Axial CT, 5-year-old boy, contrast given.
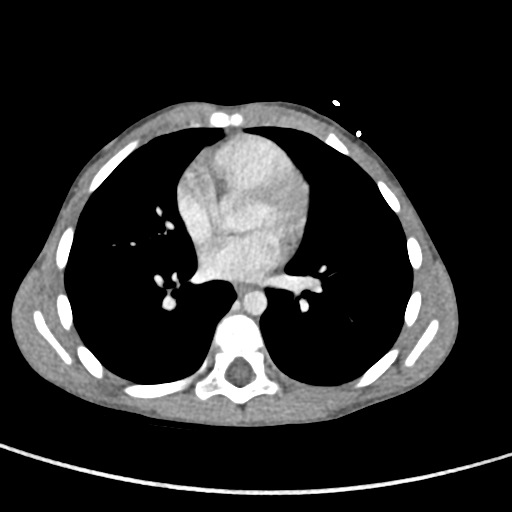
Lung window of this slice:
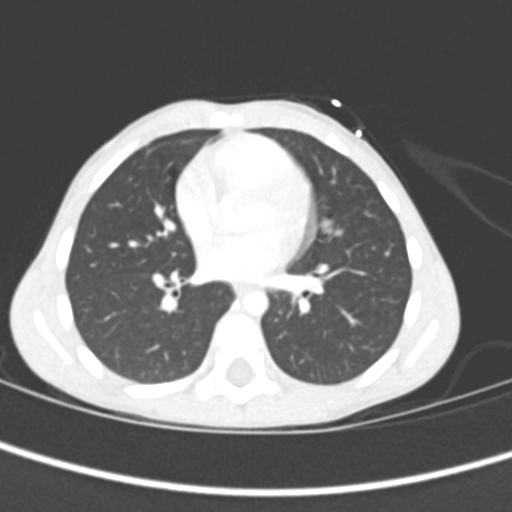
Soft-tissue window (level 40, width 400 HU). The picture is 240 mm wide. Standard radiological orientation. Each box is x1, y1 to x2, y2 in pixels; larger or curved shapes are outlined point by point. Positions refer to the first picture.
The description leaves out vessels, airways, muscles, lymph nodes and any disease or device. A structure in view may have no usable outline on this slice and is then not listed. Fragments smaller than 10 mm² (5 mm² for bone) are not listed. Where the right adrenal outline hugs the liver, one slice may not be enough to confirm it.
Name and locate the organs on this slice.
| Organ or tissue | Where |
|---|---|
| Right lung | outline [200, 129, 218, 130, 219, 136, 214, 141, 208, 140, 199, 149, 175, 183, 175, 207, 193, 249, 195, 268, 183, 280, 176, 269, 168, 279, 161, 273, 154, 273, 151, 279, 164, 292, 159, 308, 168, 313, 177, 309, 177, 294, 186, 286, 224, 282, 231, 287, 234, 297, 215, 323, 207, 350, 195, 370, 170, 381, 141, 383, 107, 367, 82, 338, 66, 288, 66, 269, 80, 217, 104, 181, 129, 156, 153, 140, 183, 130] with a hole [157, 203, 176, 225, 176, 229, 167, 236, 155, 233, 163, 230, 163, 224, 153, 211]; area 56.1 cm² |
| Heart | outline [240, 133, 258, 136, 276, 145, 308, 189, 303, 228, 293, 251, 279, 267, 256, 277, 229, 275, 204, 265, 198, 258, 178, 206, 178, 186, 190, 166, 222, 139]; area 31.5 cm² |
| Vertebral canal | outline [237, 357, 243, 358, 249, 364, 253, 371, 252, 379, 243, 387, 236, 387, 227, 378, 227, 368, 229, 364] |
| Esophagus | x1=238 y1=284 x2=251 y2=297 |
| Left lung | outline [260, 128, 282, 128, 308, 134, 348, 158, 371, 179, 395, 215, 405, 239, 411, 287, 401, 326, 393, 342, 376, 361, 358, 375, 340, 383, 311, 383, 289, 375, 272, 358, 262, 332, 260, 321, 270, 304, 269, 292, 288, 292, 299, 313, 306, 314, 310, 310, 309, 295, 322, 294, 324, 281, 340, 271, 327, 273, 326, 263, 320, 263, 313, 273, 287, 271, 288, 266, 309, 246, 318, 229, 312, 184, 277, 141, 255, 131]; area 50.0 cm² |
| Bone | outline [36, 311, 38, 311, 41, 314, 51, 334, 69, 356, 71, 360, 70, 363, 66, 363, 54, 347, 39, 332, 34, 321, 34, 313]; x1=56 y1=228 x2=72 y2=267; x1=57 y1=295 x2=71 y2=329; x1=78 y1=346 x2=102 y2=377; outline [133, 142, 136, 143, 135, 146, 94, 189, 90, 190, 92, 181, 100, 169, 118, 152]; outline [185, 380, 187, 381, 180, 389, 157, 397, 136, 397, 130, 395, 126, 391, 127, 388, 136, 385, 157, 385]; outline [235, 315, 251, 320, 257, 327, 262, 345, 256, 351, 263, 356, 266, 378, 273, 382, 277, 389, 271, 394, 261, 393, 241, 403, 234, 402, 221, 393, 201, 399, 196, 394, 196, 385, 214, 369, 216, 355, 222, 351, 215, 341, 218, 327, 226, 318] with a hole [237, 355, 243, 356, 251, 364, 256, 374, 256, 378, 242, 388, 237, 388, 224, 379, 225, 369]; x1=210 y1=112 x2=242 y2=126; x1=326 y1=133 x2=347 y2=153; outline [392, 350, 396, 350, 397, 354, 389, 366, 372, 382, 366, 385, 359, 386, 358, 384, 366, 372]; x1=378 y1=182 x2=399 y2=211; x1=405 y1=292 x2=420 y2=325; outline [433, 320, 436, 320, 438, 325, 432, 339, 421, 351, 414, 362, 411, 365, 406, 365, 406, 359]; x1=407 y1=238 x2=422 y2=268 |
| Body surface (skin) | outline [183, 102, 296, 104, 334, 121, 377, 155, 400, 185, 429, 235, 455, 294, 458, 319, 455, 340, 444, 361, 427, 379, 404, 393, 328, 421, 269, 427, 223, 427, 165, 421, 102, 407, 60, 389, 32, 368, 14, 337, 12, 306, 16, 292, 44, 245, 74, 181, 91, 158, 127, 128, 158, 110] |